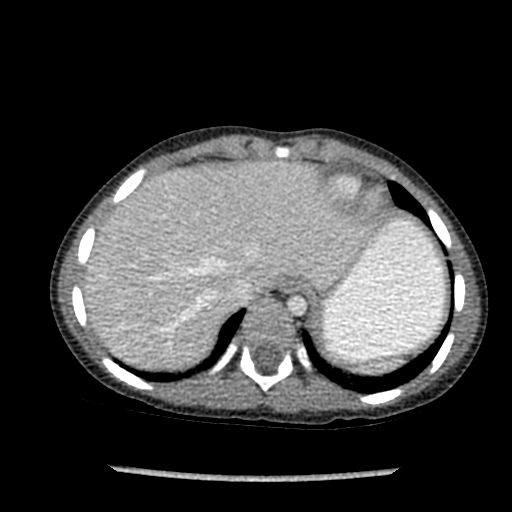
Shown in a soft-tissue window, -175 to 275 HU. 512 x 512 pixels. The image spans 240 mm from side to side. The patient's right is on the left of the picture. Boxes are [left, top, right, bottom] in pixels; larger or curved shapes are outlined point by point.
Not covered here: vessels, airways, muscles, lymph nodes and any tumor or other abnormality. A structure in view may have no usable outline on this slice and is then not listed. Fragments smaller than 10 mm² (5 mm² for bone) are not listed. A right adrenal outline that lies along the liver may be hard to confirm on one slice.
CT, axial slice, 3-year-old girl, IV and oral contrast given.
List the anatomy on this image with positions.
| Organ or tissue | Where |
|---|---|
| Liver | outline 262,160 295,161 317,167 323,197 333,208 356,220 377,221 332,286 323,292 296,271 277,275 256,297 232,310 219,324 207,353 183,369 142,369 113,354 98,336 83,294 88,262 96,238 108,219 154,175 186,166 214,168 |
| Right lung | outline 240,311 243,313 243,315 231,339 216,360 212,364 208,365 206,363 206,360 211,355 216,346 222,326 231,316 |
| Spinal canal | [249, 340, 283, 371] |
| Esophagus | [273, 273, 314, 296] |
| Left lung | outline 305,336 309,338 314,350 327,365 339,370 349,379 358,377 382,377 390,374 418,357 441,336 443,336 443,338 432,359 412,378 388,389 365,392 353,387 345,387 321,372 313,363 308,353 304,342; outline 390,182 395,182 400,185 415,199 424,210 427,216 427,221 423,220 411,211 398,206 395,203 388,186 |
| Stomach | outline 396,209 420,222 443,255 449,284 445,323 433,340 414,351 358,362 333,360 325,354 318,338 320,300 336,285 371,238 379,219 |
| Heart | outline 339,167 356,168 379,177 391,198 390,206 376,216 355,217 333,204 326,195 324,179 329,171 |
| Spleen | [352, 358, 405, 376] |
| Bones | [72, 287, 86, 324]; [77, 229, 94, 262]; outline 106,358 147,384 150,387 150,389 138,388 115,376 105,365 104,360; [114, 170, 143, 201]; outline 232,344 235,346 235,350 227,362 223,366 215,370 216,366 226,354; outline 246,348 250,356 250,359 253,363 254,370 259,375 265,377 276,375 278,373 279,365 286,356 288,356 290,359 292,367 291,371 285,377 273,383 267,389 264,390 256,381 243,371 240,365 243,352; [276, 148, 288, 157]; [298, 347, 309, 366]; [362, 389, 399, 404]; [429, 211, 451, 245]; [431, 334, 453, 372]; [454, 275, 465, 309] |
| Skin surface | outline 226,125 269,130 325,128 352,134 404,161 449,207 469,237 481,264 487,289 487,320 475,355 446,392 414,409 378,419 314,425 217,419 177,414 123,396 98,381 76,359 59,331 50,301 54,259 69,227 91,197 148,148 184,132 |